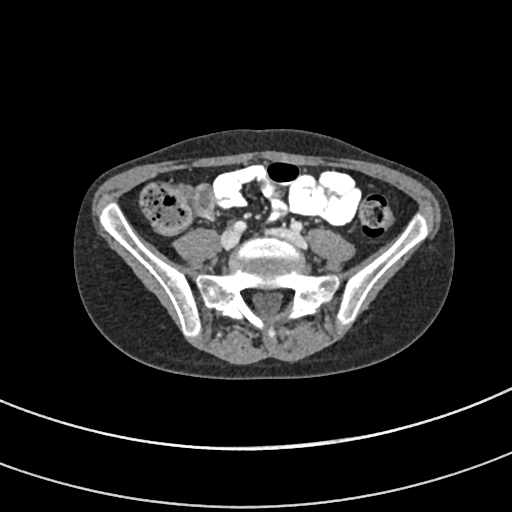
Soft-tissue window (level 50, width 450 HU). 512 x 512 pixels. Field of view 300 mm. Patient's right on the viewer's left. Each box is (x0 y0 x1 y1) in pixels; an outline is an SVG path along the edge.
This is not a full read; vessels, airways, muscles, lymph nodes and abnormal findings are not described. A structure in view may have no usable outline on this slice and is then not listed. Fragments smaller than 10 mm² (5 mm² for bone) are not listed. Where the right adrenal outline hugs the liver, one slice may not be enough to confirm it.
Axial CT, 10-year-old female, contrast given.
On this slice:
- Small intestine: outline M275 160L297 165L302 175H312L316 181L324 171L349 175L361 192L351 221L335 226L316 215L288 212L278 220L266 223L271 206L255 179L244 183L239 190L246 206L225 209L216 205L213 220L195 217L190 197L198 184H212L219 174L254 164L267 166Z
- Large intestine: (139 181 193 235); (358 193 394 239)
- Skeleton: outline M112 203L117 206L140 242L156 257L181 273L185 278L199 321V331L195 335L184 333L176 309L156 277L103 226L100 216L102 211Z; outline M238 270L270 280L294 271L304 276L336 277L339 283L330 298L323 301L313 313L297 317H290L296 291L293 288L270 283L241 289L239 293L244 303L262 323V326L258 327L243 314L240 318H234L225 315L215 307L207 306L198 287L199 276H228Z; (238 238 298 258); outline M417 215H420L425 220L427 228L426 235L383 272L365 295L353 319L347 323H342L338 318V314L349 280L387 251Z
- Outer skin contour: outline M239 128L256 131L291 128L330 136L415 170L442 192L453 222V273L439 312L410 345L372 365L332 375L300 379H212L171 373L141 363L113 345L100 332L82 302L74 273L76 221L90 187L111 168L135 158L189 138Z